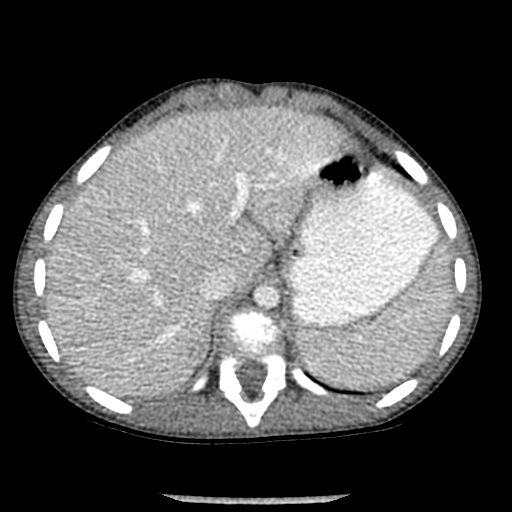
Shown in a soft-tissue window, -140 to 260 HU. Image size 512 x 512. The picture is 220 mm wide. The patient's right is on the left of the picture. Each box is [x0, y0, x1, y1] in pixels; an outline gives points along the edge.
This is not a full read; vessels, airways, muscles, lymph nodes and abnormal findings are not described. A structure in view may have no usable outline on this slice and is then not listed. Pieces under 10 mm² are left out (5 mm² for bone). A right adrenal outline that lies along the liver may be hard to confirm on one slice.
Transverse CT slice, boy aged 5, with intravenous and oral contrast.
On this slice:
The spinal canal is at [236, 359, 267, 389]. Liver at outline 254,105 284,107 319,115 344,130 349,140 319,163 297,218 259,271 245,287 218,303 185,362 182,382 176,391 160,399 140,400 114,395 87,382 76,373 64,355 50,323 46,304 48,259 72,200 117,150 150,125 191,110. Spleen: outline 443,239 451,261 451,311 435,347 413,373 388,387 355,390 328,384 306,370 297,352 294,334 297,329 347,328 375,317 410,288. Stomach: outline 347,146 363,150 380,168 410,189 440,225 441,235 412,282 370,317 338,327 297,327 292,321 290,287 280,255 298,227 317,170 334,152. The right adrenal gland is at outline 209,328 211,339 209,349 194,373 189,378 184,380 186,368 192,353 200,339. The bones are at [34, 259, 45, 295]; [38, 321, 59, 360]; [44, 205, 63, 240]; [78, 146, 109, 182]; outline 88,387 95,387 113,396 130,406 131,409 128,413 121,413 111,410 96,401 87,390; [196, 376, 207, 389]; outline 274,355 281,358 285,365 285,384 276,392 275,397 264,410 257,424 250,426 236,405 220,388 221,364 231,357 238,362 232,367 234,368 233,372 241,387 239,392 240,397 244,402 255,403 261,401 265,393 262,386 268,374 268,364 262,361 262,359; [232, 312, 273, 341]; [293, 369, 323, 394]; [377, 380, 416, 407]; [396, 151, 427, 183]; [438, 203, 456, 238]; [440, 315, 459, 354]; [454, 258, 466, 291]. Skin surface at outline 203,78 292,81 336,92 364,107 398,133 439,176 459,205 471,231 480,266 481,303 477,323 467,347 449,374 427,397 404,414 372,427 314,435 255,439 165,437 128,429 83,411 60,394 30,358 16,326 12,286 18,251 36,209 70,165 128,112 170,87.